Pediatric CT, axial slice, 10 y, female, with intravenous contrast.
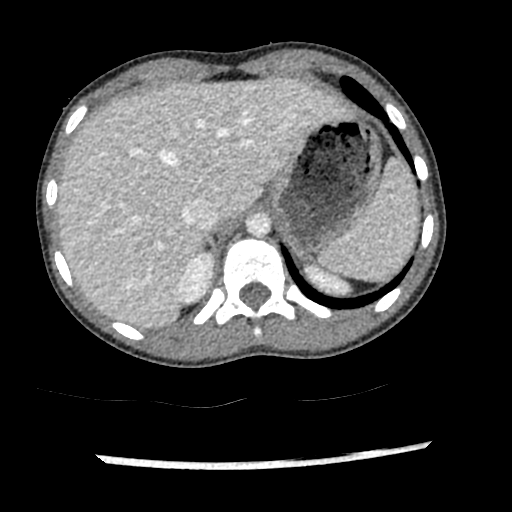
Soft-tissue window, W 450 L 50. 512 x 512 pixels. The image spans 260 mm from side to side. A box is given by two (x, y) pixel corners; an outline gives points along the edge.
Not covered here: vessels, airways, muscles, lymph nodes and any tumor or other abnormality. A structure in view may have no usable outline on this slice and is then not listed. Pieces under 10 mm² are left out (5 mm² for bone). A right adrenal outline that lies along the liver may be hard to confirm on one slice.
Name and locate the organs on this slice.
The liver is at outline (264, 79) (303, 82) (355, 117) (330, 118) (311, 125) (281, 170) (233, 227) (214, 231) (213, 227) (220, 218) (220, 207) (209, 197) (195, 195) (183, 205) (180, 219) (192, 228) (204, 230) (206, 237) (202, 248) (178, 278) (176, 300) (180, 313) (171, 323) (151, 328) (102, 313) (87, 298) (74, 277) (60, 235) (59, 200) (64, 170) (85, 124) (105, 105) (138, 92) (199, 83). Right kidney at (178, 251)-(214, 305). Right adrenal at (208, 236)-(217, 257). Vertebral canal: (242, 283)-(265, 305). The stomach is at outline (356, 118) (371, 125) (379, 138) (379, 179) (355, 218) (325, 246) (310, 252) (285, 234) (278, 224) (272, 205) (275, 183) (311, 127) (324, 121). Left lung at outline (287, 253) (302, 280) (310, 288) (322, 296) (328, 298) (336, 298) (339, 300) (347, 300) (350, 298) (359, 298) (361, 296) (366, 296) (374, 293) (377, 293) (379, 295) (372, 301) (360, 305) (358, 307) (330, 307) (322, 303) (319, 303) (311, 299) (294, 280) (287, 263); outline (343, 77) (347, 77) (354, 80) (370, 94) (385, 113) (386, 120) (381, 119) (373, 113) (371, 113) (349, 97) (342, 87) (341, 80); (382, 277)-(400, 292); outline (390, 124) (398, 132) (408, 153) (408, 158) (402, 152) (402, 150) (395, 141) (393, 135) (390, 132) (387, 125). The left adrenal is at (288, 239)-(316, 262). Left kidney at outline (306, 263) (319, 266) (342, 278) (351, 285) (351, 293) (344, 296) (338, 296) (326, 293) (317, 288) (310, 282) (304, 273) (303, 265). Spleen: outline (391, 156) (405, 163) (417, 193) (419, 224) (411, 253) (402, 267) (384, 281) (358, 279) (327, 268) (318, 260) (318, 254) (366, 207). Bone: (46, 180)-(58, 205); (54, 251)-(71, 285); (66, 106)-(86, 133); (112, 322)-(142, 339); outline (243, 240) (265, 242) (275, 248) (284, 274) (282, 296) (293, 308) (293, 318) (289, 319) (275, 312) (260, 316) (246, 316) (240, 313) (223, 323) (218, 323) (214, 311) (203, 323) (194, 323) (194, 318) (216, 288) (222, 291) (223, 300) (226, 300) (227, 290) (223, 280) (225, 260) (229, 249) with a hole (251, 280) (260, 281) (272, 293) (257, 313) (238, 296) (240, 288); (254, 327)-(260, 335); outline (292, 285) (294, 285) (304, 297) (326, 308) (329, 311) (330, 315) (325, 318) (319, 317) (296, 301) (288, 299) (286, 297) (286, 292); (375, 288)-(400, 311); (386, 104)-(405, 128); (414, 156)-(427, 180); (422, 215)-(433, 247). The body surface (skin) is at outline (276, 42) (321, 44) (355, 56) (377, 71) (415, 116) (433, 152) (445, 210) (443, 249) (429, 285) (412, 309) (391, 328) (358, 347) (327, 357) (258, 355) (204, 367) (176, 367) (147, 361) (110, 345) (80, 323) (62, 302) (52, 285) (42, 254) (36, 218) (36, 190) (46, 147) (61, 113) (71, 99) (93, 80) (140, 56) (169, 50) (230, 52).